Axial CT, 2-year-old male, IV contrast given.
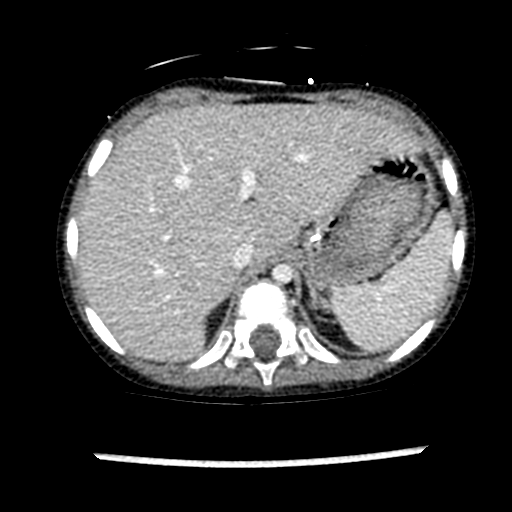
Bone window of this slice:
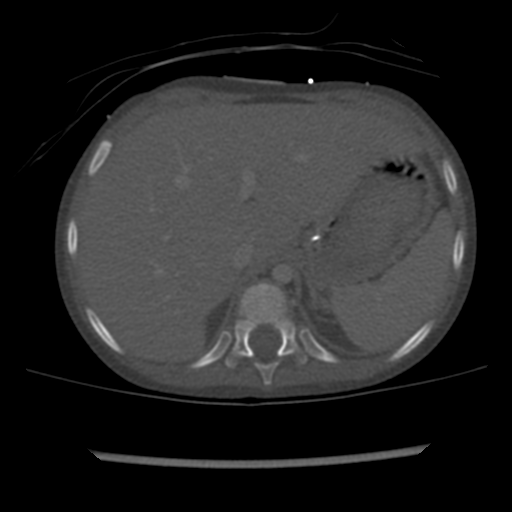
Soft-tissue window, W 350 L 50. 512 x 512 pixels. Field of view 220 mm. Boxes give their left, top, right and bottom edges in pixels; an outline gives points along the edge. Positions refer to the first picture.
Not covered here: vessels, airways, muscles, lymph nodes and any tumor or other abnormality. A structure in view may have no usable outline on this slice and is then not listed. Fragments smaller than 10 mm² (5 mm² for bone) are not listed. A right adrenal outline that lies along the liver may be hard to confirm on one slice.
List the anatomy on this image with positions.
Liver: outline (210, 105) (321, 105) (354, 109) (407, 131) (418, 150) (415, 153) (383, 153) (370, 159) (325, 217) (305, 224) (284, 250) (268, 258) (257, 259) (238, 272) (204, 316) (204, 342) (195, 357) (184, 361) (149, 359) (126, 347) (91, 301) (82, 259) (84, 208) (93, 181) (116, 145) (132, 129) (164, 112)
Spinal canal: left=250, top=328, right=281, bottom=355
Stomach: outline (396, 154) (416, 156) (433, 182) (435, 204) (428, 223) (396, 259) (377, 273) (346, 282) (318, 283) (313, 277) (306, 250) (308, 236) (337, 208) (373, 159)
Left adrenal gland: left=309, top=283, right=328, bottom=311
Spleen: outline (442, 207) (446, 207) (451, 215) (454, 235) (449, 270) (437, 303) (401, 340) (377, 351) (359, 348) (345, 334) (331, 309) (330, 288) (364, 284) (384, 272) (423, 235)
Skeleton: left=67, top=219, right=78, bottom=256; outline (87, 308) (91, 309) (101, 320) (122, 349) (122, 353) (111, 348) (98, 335) (88, 319) (86, 312); left=88, top=140, right=111, bottom=175; outline (223, 331) (229, 332) (231, 339) (221, 356) (213, 362) (202, 367) (191, 367) (193, 363) (214, 346); outline (259, 283) (276, 286) (282, 292) (286, 309) (283, 314) (295, 327) (297, 346) (307, 356) (304, 364) (298, 365) (294, 352) (280, 357) (277, 355) (276, 352) (281, 345) (280, 332) (273, 324) (262, 322) (249, 334) (248, 343) (253, 351) (253, 356) (240, 356) (233, 369) (225, 365) (224, 361) (231, 353) (236, 341) (234, 333) (236, 322) (246, 318) (239, 312) (243, 294) (248, 288); left=254, top=362, right=278, bottom=384; outline (303, 328) (306, 328) (313, 338) (337, 361) (334, 363) (326, 362) (310, 354) (306, 350) (299, 336) (299, 333); outline (429, 321) (433, 322) (428, 333) (414, 348) (397, 359) (389, 359) (397, 349) (416, 331); left=442, top=160, right=457, bottom=194; left=452, top=231, right=464, bottom=269
Outer skin contour: outline (193, 76) (231, 76) (281, 82) (355, 82) (381, 86) (412, 100) (444, 134) (461, 161) (471, 189) (475, 218) (474, 263) (465, 298) (455, 318) (439, 341) (417, 362) (389, 379) (346, 391) (293, 397) (211, 398) (167, 393) (136, 385) (109, 367) (88, 344) (68, 311) (58, 280) (55, 242) (64, 191) (87, 147) (117, 108) (148, 90)